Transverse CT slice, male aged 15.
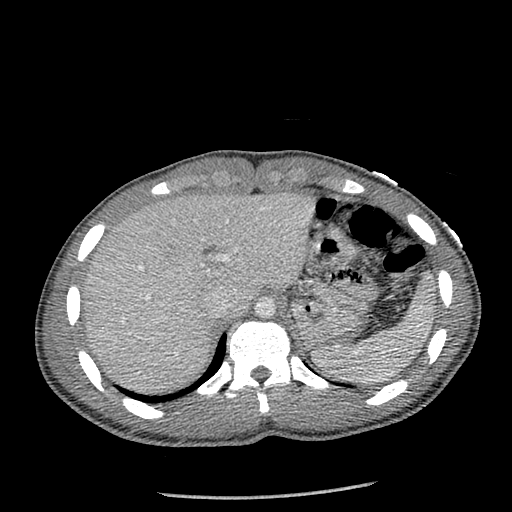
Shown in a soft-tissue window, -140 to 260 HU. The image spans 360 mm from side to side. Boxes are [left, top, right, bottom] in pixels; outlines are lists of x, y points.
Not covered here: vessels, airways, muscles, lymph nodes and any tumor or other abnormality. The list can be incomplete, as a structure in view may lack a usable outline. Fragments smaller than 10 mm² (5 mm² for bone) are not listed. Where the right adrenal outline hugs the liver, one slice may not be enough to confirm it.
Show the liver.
Outline 254,194 309,194 313,198 299,277 289,285 260,291 240,312 226,321 216,334 206,366 185,387 167,393 144,394 114,382 95,360 83,323 86,274 101,243 123,220 155,202; about 156.1 cm² on this slice.
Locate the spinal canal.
Outline 257,367 264,367 269,370 269,374 265,379 257,380 251,375 251,371.
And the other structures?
Right lung: outline 222,338 225,341 225,351 223,353 221,362 217,370 211,376 203,380 202,377 212,363 214,356 216,354 216,349; about 1.8 cm² on this slice
Spleen: outline 428,268 435,284 433,320 420,352 405,368 382,380 354,383 333,377 314,363 310,356 314,347 352,343 392,328 406,311; about 28.3 cm² on this slice
Stomach: outline 293,300 309,300 350,309 359,316 361,328 355,337 345,341 310,343 302,338 292,317 290,304; outline 326,225 335,226 348,235 355,250 355,257 350,261 335,267 326,269 314,268 308,263 308,251 315,233 321,227; about 20.2 cm² on this slice
Pancreas: outline 317,282 327,284 352,298 367,303 369,306 366,309 358,310 351,307 323,301 318,298 314,292 314,285; about 3.7 cm² on this slice
Small intestine: outline 348,265 359,266 371,275 378,288 378,296 374,302 369,303 363,301 343,289 327,282 323,278 324,272; about 6.6 cm² on this slice
Large intestine: outline 323,195 378,206 408,225 425,247 427,260 407,291 399,293 392,290 379,268 342,226 316,220 315,203; about 26.4 cm² on this slice
Skeleton: outline 71,288 75,288 79,292 79,315 73,323 69,321 66,310 66,297 68,291; outline 97,225 101,225 103,227 103,233 93,248 81,260 78,258 80,244 88,231; outline 81,352 86,353 92,359 98,369 102,389 100,390 91,382 80,365 79,354; outline 127,398 142,402 158,410 161,413 161,415 155,418 140,417 126,408 124,405 124,400; [153, 183, 168, 193]; outline 245,322 269,323 282,328 289,343 286,359 289,362 294,356 297,357 327,385 316,389 292,376 287,382 266,385 271,371 263,365 258,365 250,372 257,383 255,386 233,389 230,386 232,382 230,379 213,394 200,393 198,390 200,386 225,362 231,368 234,366 230,357 229,342 238,327; [258, 394, 268, 412]; [344, 180, 362, 193]; outline 398,381 403,381 406,384 406,387 402,392 378,405 374,405 368,402 368,400 382,388; outline 411,214 422,219 430,227 435,235 435,241 433,243 430,243 420,237 412,228 408,222 408,217; outline 439,330 445,331 445,341 437,357 433,361 430,361 428,346 434,334; outline 442,271 446,272 451,279 451,301 447,305 445,304 440,295 440,290 438,286 438,277 440,272
Outer skin contour: outline 216,150 303,150 350,162 396,182 431,209 456,234 471,263 479,289 479,328 466,359 427,405 391,425 327,441 273,436 245,445 158,447 129,441 102,429 72,409 51,389 38,364 34,326 44,282 68,236 96,205 127,182 174,162